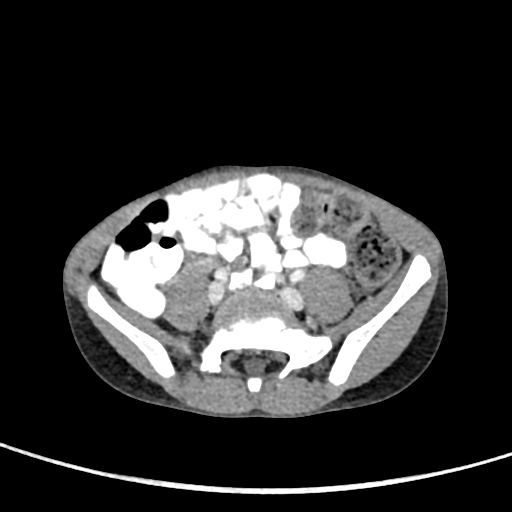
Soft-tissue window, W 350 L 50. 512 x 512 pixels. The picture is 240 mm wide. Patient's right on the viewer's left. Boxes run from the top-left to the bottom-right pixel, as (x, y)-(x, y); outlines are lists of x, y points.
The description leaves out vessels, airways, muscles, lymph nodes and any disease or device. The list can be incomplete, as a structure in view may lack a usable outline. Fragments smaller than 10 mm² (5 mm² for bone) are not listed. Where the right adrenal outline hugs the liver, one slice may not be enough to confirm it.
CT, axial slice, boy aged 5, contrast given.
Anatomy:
| Label | Position |
|---|---|
| Small intestine | outline (256, 171) (299, 183) (299, 200) (289, 218) (291, 232) (300, 239) (322, 233) (340, 240) (346, 251) (346, 261) (341, 267) (310, 264) (288, 268) (275, 276) (272, 289) (241, 287) (230, 291) (225, 265) (207, 274) (178, 271) (158, 288) (130, 264) (128, 256) (146, 248) (153, 239) (152, 228) (140, 215) (140, 210) (150, 201) (165, 193) (198, 189) |
| Large intestine | outline (135, 215) (140, 216) (148, 225) (152, 237) (145, 247) (130, 252) (126, 256) (126, 260) (143, 280) (164, 296) (163, 310) (155, 318) (147, 317) (123, 303) (100, 278) (100, 270) (110, 242); (268, 214)-(277, 225); outline (306, 183) (353, 196) (394, 237) (401, 263) (381, 288) (364, 293) (352, 285) (346, 268) (347, 249) (341, 239) (321, 231) (307, 237) (299, 237) (293, 232) (292, 212) (300, 201) (301, 187) |
| Skeleton | outline (92, 286) (96, 288) (107, 304) (119, 316) (160, 343) (173, 368) (174, 372) (172, 375) (168, 377) (161, 375) (134, 342) (88, 305) (88, 291); outline (268, 317) (278, 318) (286, 329) (300, 329) (312, 337) (327, 337) (331, 342) (331, 347) (316, 361) (303, 367) (293, 368) (282, 378) (279, 375) (290, 360) (290, 356) (284, 351) (263, 348) (226, 349) (220, 354) (219, 371) (212, 372) (200, 368) (204, 350) (220, 329) (229, 332) (233, 329) (231, 326) (240, 320) (253, 323); (248, 378)-(261, 391); outline (417, 255) (424, 257) (428, 263) (430, 276) (370, 338) (355, 360) (345, 381) (337, 385) (334, 384) (329, 379) (330, 372) (346, 338) (351, 332) (376, 316) (391, 301) |
| Outer skin contour | outline (220, 164) (288, 164) (320, 170) (380, 196) (429, 228) (443, 253) (448, 303) (439, 346) (417, 379) (391, 397) (356, 408) (301, 417) (216, 417) (135, 399) (109, 385) (91, 368) (76, 344) (64, 302) (63, 272) (72, 248) (88, 230) (118, 208) (184, 174) |